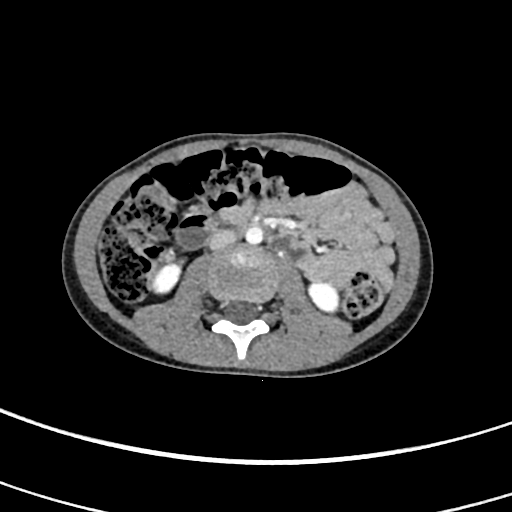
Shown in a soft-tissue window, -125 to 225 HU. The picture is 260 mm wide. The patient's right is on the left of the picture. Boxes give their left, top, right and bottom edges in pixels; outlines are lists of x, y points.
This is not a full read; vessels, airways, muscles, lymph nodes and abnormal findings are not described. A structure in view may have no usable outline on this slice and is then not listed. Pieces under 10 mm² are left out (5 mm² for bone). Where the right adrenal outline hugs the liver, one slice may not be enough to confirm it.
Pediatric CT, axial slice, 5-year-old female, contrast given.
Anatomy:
Spinal canal at left=225, top=301, right=257, bottom=325. Duodenum at left=212, top=220, right=247, bottom=236. The small intestine is at outline (352, 181) (366, 190) (369, 201) (384, 213) (393, 227) (395, 258) (391, 266) (393, 282) (388, 292) (366, 267) (355, 270) (342, 291) (324, 280) (308, 280) (286, 253) (271, 247) (272, 243) (280, 238) (294, 237) (316, 256) (327, 255) (344, 244) (331, 237) (315, 221) (292, 213) (254, 213) (249, 220) (215, 220) (210, 225) (209, 243) (199, 249) (183, 250) (175, 238) (182, 220) (190, 215) (213, 214) (249, 198) (276, 202) (310, 199) (345, 188). Large intestine: outline (246, 145) (331, 160) (348, 168) (352, 178) (339, 188) (297, 199) (250, 196) (215, 211) (203, 203) (188, 206) (181, 214) (151, 279) (146, 298) (138, 303) (125, 303) (118, 299) (104, 282) (97, 244) (112, 208) (125, 189) (158, 163) (206, 150); left=342, top=269, right=382, bottom=319. Right kidney at left=152, top=263, right=180, bottom=293. Left kidney: left=308, top=282, right=339, bottom=312. The skeleton is at outline (220, 320) (226, 320) (238, 326) (247, 325) (254, 320) (262, 320) (267, 325) (268, 330) (265, 333) (261, 333) (254, 336) (250, 340) (245, 351) (245, 356) (242, 359) (240, 359) (238, 357) (237, 349) (232, 339) (228, 335) (224, 333) (215, 332) (212, 329) (212, 326). The outer skin contour is at outline (265, 133) (303, 134) (336, 144) (382, 170) (408, 196) (425, 225) (433, 261) (429, 297) (412, 329) (390, 349) (364, 363) (334, 373) (293, 378) (178, 369) (128, 353) (97, 334) (74, 307) (62, 273) (66, 232) (86, 196) (122, 166) (170, 140) (194, 134).